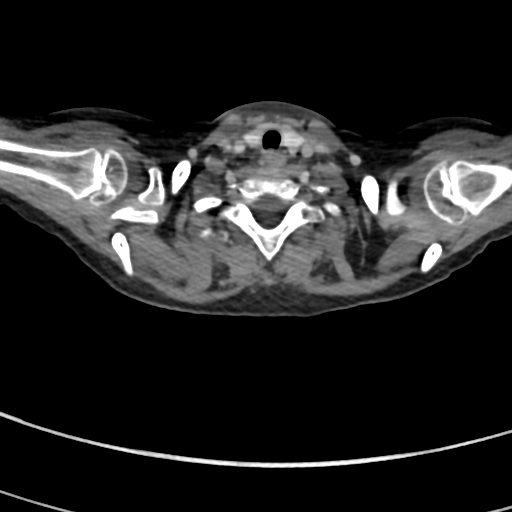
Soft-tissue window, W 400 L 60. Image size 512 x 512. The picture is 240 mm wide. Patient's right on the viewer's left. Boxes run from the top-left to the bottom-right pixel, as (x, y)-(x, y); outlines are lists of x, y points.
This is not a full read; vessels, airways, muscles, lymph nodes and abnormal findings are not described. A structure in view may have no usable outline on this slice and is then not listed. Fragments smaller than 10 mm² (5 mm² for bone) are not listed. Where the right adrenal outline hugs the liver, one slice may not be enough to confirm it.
Axial CT image, girl, 4 years old, contrast given.
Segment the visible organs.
| Organ or tissue | Where |
|---|---|
| Spinal canal | (252, 195)-(284, 228) |
| Esophagus | (271, 152)-(286, 168) |
| Skeleton | outline (1, 140) (29, 148) (59, 152) (81, 152) (93, 147) (102, 159) (108, 151) (115, 150) (125, 158) (127, 182) (121, 193) (107, 205) (102, 204) (95, 208) (90, 203) (90, 192) (76, 199) (69, 192) (41, 179) (1, 170); (111, 207)-(157, 222); (112, 233)-(131, 273); outline (151, 168) (156, 168) (159, 171) (161, 184) (163, 188) (163, 199) (161, 203) (158, 205) (144, 203) (140, 201) (138, 198) (140, 194) (146, 191) (150, 185) (151, 176) (149, 171); (172, 160)-(190, 193); (195, 197)-(220, 211); outline (301, 201) (311, 208) (319, 208) (324, 218) (320, 221) (307, 221) (296, 227) (284, 238) (277, 251) (269, 259) (250, 235) (224, 215) (224, 212) (238, 203) (242, 203) (247, 207) (253, 219) (260, 227) (265, 230) (272, 230) (281, 223) (288, 210) (294, 204); (240, 180)-(299, 199); (361, 176)-(378, 213); (388, 184)-(402, 214); outline (444, 160) (450, 167) (456, 162) (502, 166) (510, 170) (510, 185) (477, 214) (470, 212) (465, 224) (449, 225) (430, 208) (424, 197) (425, 190) (422, 185) (428, 172); (422, 243)-(441, 270) |
| Outer skin contour | outline (1, 101) (33, 112) (108, 107) (167, 123) (202, 120) (251, 102) (278, 101) (303, 106) (368, 136) (382, 136) (423, 120) (445, 116) (510, 124) (511, 235) (489, 246) (441, 281) (388, 302) (306, 317) (202, 315) (148, 305) (113, 289) (55, 237) (1, 207) |